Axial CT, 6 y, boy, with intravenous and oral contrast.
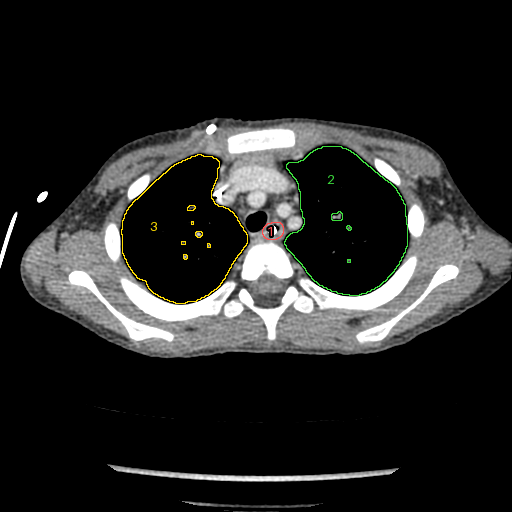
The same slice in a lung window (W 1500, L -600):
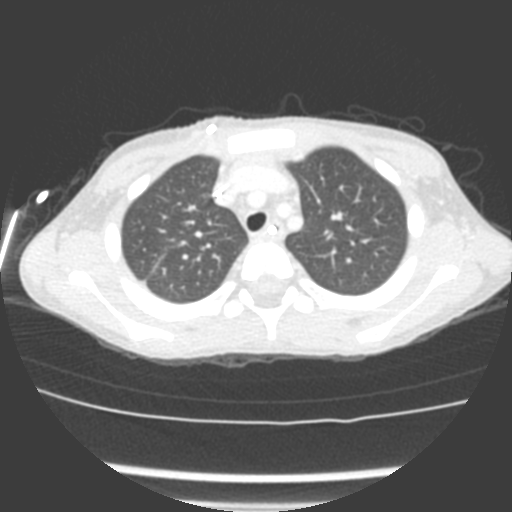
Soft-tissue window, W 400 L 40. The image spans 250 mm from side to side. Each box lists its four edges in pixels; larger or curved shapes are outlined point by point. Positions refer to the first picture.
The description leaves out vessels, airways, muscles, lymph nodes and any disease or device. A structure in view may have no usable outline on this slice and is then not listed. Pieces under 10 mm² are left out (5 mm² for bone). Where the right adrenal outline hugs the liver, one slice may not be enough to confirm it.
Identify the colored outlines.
1: esophagus
2: left lung
3: right lung
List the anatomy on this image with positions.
Spinal canal: outline (268, 274) (278, 278) (284, 285) (284, 290) (279, 302) (272, 307) (266, 307) (257, 303) (252, 296) (251, 292) (251, 286) (254, 281) (259, 277)
Right lung: outline (197, 154) (212, 156) (219, 161) (211, 197) (216, 204) (234, 213) (247, 234) (247, 243) (216, 289) (196, 301) (175, 303) (153, 293) (128, 266) (122, 253) (122, 220) (132, 202) (156, 179) (174, 164)
Left lung: outline (322, 146) (341, 146) (356, 154) (396, 188) (405, 204) (407, 246) (399, 264) (379, 286) (359, 295) (337, 293) (319, 285) (284, 244) (286, 237) (304, 223) (298, 184) (286, 164) (302, 160)
Thymus: outline (264, 152) (270, 152) (273, 155) (276, 169) (255, 162) (247, 163) (234, 169) (230, 168) (230, 166) (238, 160)
Esophagus: left=262, top=222, right=283, bottom=239
Skeleton: outline (76, 270) (85, 272) (91, 278) (97, 290) (115, 310) (130, 320) (170, 333) (173, 336) (172, 339) (170, 341) (162, 337) (147, 337) (140, 340) (135, 340) (131, 338) (126, 327) (93, 292) (85, 286) (76, 285) (69, 282) (69, 275); outline (112, 224) (116, 227) (119, 234) (119, 252) (115, 259) (112, 259) (108, 255) (105, 247) (106, 230) (108, 226); outline (123, 280) (130, 281) (154, 297) (173, 305) (192, 304) (208, 297) (228, 282) (232, 282) (234, 285) (217, 313) (198, 315) (187, 320) (169, 321) (152, 316) (140, 309) (127, 295) (122, 284); left=128, top=176, right=149, bottom=198; left=224, top=301, right=242, bottom=317; outline (274, 129) (284, 129) (292, 131) (294, 135) (293, 145) (287, 147) (275, 147) (260, 150) (243, 151) (239, 153) (231, 153) (228, 149) (228, 139) (232, 136) (252, 131); outline (290, 287) (293, 287) (296, 290) (297, 296) (280, 314) (275, 325) (275, 336) (273, 339) (270, 339) (268, 337) (268, 330) (264, 320) (240, 299) (239, 293) (241, 290) (244, 289) (250, 295) (253, 301) (252, 305) (255, 308) (267, 310) (280, 307) (284, 303) (282, 301) (282, 298); outline (270, 243) (281, 248) (284, 252) (291, 266) (291, 275) (284, 278) (279, 278) (266, 266) (265, 269) (254, 280) (244, 279) (242, 277) (242, 267) (249, 250) (256, 245); left=294, top=296, right=312, bottom=312; outline (410, 258) (415, 259) (415, 266) (406, 284) (399, 293) (390, 300) (372, 309) (359, 310) (339, 307) (321, 308) (300, 283) (302, 279) (309, 280) (320, 288) (340, 296) (364, 296) (386, 283); outline (444, 265) (453, 265) (458, 269) (458, 272) (454, 278) (444, 281) (435, 286) (419, 303) (404, 314) (390, 328) (387, 334) (380, 340) (366, 340) (361, 342) (358, 340) (356, 336) (359, 333) (389, 321) (415, 302) (425, 291) (435, 273) (440, 267); left=375, top=160, right=400, bottom=183; left=408, top=205, right=424, bottom=235
Outer skin contour: outline (214, 118) (251, 121) (316, 118) (385, 128) (420, 140) (437, 153) (476, 212) (490, 226) (510, 238) (510, 282) (470, 309) (409, 341) (382, 351) (357, 355) (232, 352) (201, 357) (152, 357) (99, 337) (48, 309) (28, 292) (22, 279) (22, 259) (26, 249) (119, 148) (150, 134)